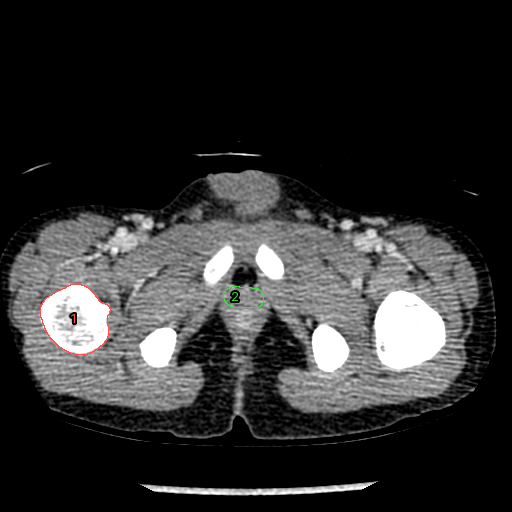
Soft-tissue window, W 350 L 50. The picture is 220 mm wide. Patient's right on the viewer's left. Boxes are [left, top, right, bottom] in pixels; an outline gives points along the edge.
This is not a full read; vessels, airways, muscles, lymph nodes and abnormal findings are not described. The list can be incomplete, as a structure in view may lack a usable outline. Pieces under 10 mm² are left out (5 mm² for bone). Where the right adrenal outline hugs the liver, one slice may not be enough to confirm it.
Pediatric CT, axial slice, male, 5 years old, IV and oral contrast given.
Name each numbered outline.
1: right proximal femur
2: prostate
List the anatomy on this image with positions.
The right proximal femur is at outline 70,284 88,287 101,302 110,308 107,316 107,339 97,349 87,354 74,354 59,347 47,334 40,317 40,306 44,299. The prostate is at [223, 286, 263, 307]. Rectum at [226, 309, 265, 340]. Left proximal femur at outline 393,290 403,290 416,295 437,311 445,323 445,337 440,347 426,360 399,369 384,365 376,353 374,344 376,310. The other bones are at [140, 327, 176, 367]; [204, 246, 233, 283]; [256, 245, 283, 279]; [312, 324, 349, 372]. Skin surface: outline 238,169 284,174 343,206 428,218 447,224 468,237 487,266 496,314 493,347 472,389 448,407 388,427 354,435 306,440 268,440 242,429 207,439 128,432 70,417 51,406 22,359 1,304 1,245 27,221 55,208 88,204 154,207 168,201 202,176.